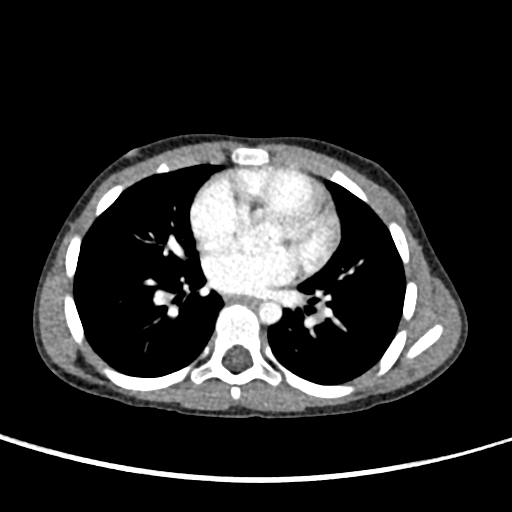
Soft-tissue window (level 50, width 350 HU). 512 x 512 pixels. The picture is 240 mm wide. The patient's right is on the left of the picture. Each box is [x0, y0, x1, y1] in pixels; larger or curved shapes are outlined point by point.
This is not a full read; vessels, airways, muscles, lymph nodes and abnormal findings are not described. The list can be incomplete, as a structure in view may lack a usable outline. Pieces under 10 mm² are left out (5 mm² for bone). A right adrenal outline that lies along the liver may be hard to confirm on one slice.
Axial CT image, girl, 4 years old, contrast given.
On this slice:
[{"structure": "spinal canal", "location": ["[226, 350, 247, 371]"]},
{"structure": "right lung", "location": ["outline 195,166 214,168 195,188 187,210 189,231 203,282 193,288 182,274 177,279 179,286 170,289 150,275 140,279 144,287 153,291 149,298 153,308 163,308 164,311 133,331 138,334 149,330 164,319 176,321 180,309 191,295 207,298 216,294 221,306 205,344 188,363 162,375 131,375 111,365 93,347 84,330 74,293 82,243 94,223 129,188 153,176 with a hole 170,218 177,224 176,236 184,239 189,262 181,262 171,255 165,258 159,248 143,244 130,233 134,231 147,237 150,229 159,241 164,241 170,230 with a hole 152,332 154,333 148,346 149,356 147,358 141,350 143,343"]},
{"structure": "left lung", "location": ["outline 332,183 360,200 385,227 401,262 404,288 401,313 383,352 354,377 336,383 320,383 289,369 272,350 268,332 282,323 287,311 300,315 300,325 312,340 319,338 317,327 328,321 344,334 350,331 332,306 337,302 331,291 315,287 308,293 300,288 328,264 344,236 340,208 330,188 with a hole 363,255 366,261 352,276 328,284 342,265 347,268"]},
{"structure": "heart", "location": ["outline 260,166 287,168 316,180 334,207 338,241 320,268 291,285 261,293 222,291 214,287 204,273 192,227 192,205 201,188 217,175 228,170"]},
{"structure": "esophagus", "location": ["[223, 294, 258, 309]"]},
{"structure": "right nipple region", "location": ["[125, 149, 137, 157]"]},
{"structure": "bones", "location": ["[65, 237, 79, 276]", "[65, 297, 82, 342]", "[96, 186, 121, 214]", "outline 184,368 189,369 179,381 172,383 168,386 153,390 133,390 122,387 115,383 105,372 105,370 110,370 130,377 158,378 177,372", "outline 234,305 244,306 256,317 259,353 280,377 275,385 260,377 255,377 242,384 228,383 216,376 208,377 199,383 192,379 192,372 206,364 212,357 218,336 217,323 222,311 with a hole 235,343 242,344 250,351 254,364 237,375 231,374 221,364 221,357 224,352", "[233, 148, 267, 164]", "outline 280,366 308,382 321,386 350,387 351,390 344,395 329,398 318,397 308,394 290,384", "outline 336,171 342,173 352,181 363,192 366,198 364,200 362,199 341,184 333,181 331,177", "outline 402,331 405,332 405,341 403,347 391,366 381,374 379,372 381,369 381,360 395,337", "[390, 223, 408, 262]", "[403, 283, 416, 318]", "outline 436,325 439,325 441,327 441,333 438,338 418,354 413,357 409,357 408,352 412,346"]},
{"structure": "skin surface", "location": ["outline 194,133 314,138 355,152 384,169 411,202 462,303 467,331 463,347 452,364 425,386 394,401 354,413 288,421 200,417 137,407 84,392 58,377 38,351 33,310 42,269 62,225 88,186 118,158 150,142"]}]